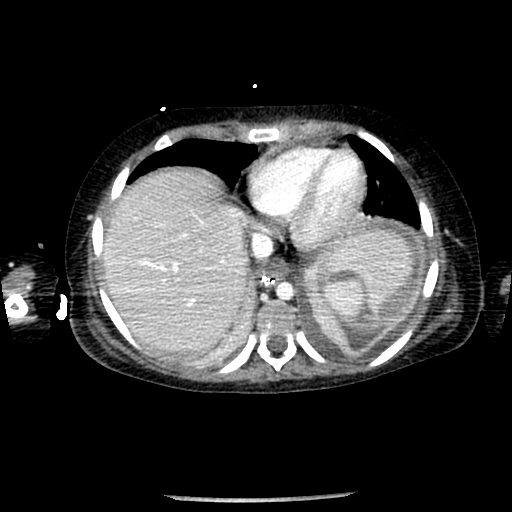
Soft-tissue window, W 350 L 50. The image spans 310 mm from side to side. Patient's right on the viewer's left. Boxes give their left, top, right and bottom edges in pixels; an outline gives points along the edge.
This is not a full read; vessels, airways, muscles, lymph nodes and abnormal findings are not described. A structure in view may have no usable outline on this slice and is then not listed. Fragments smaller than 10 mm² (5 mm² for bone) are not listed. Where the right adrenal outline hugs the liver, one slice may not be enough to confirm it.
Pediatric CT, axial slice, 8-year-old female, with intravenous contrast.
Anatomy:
| Organ or tissue | Where |
|---|---|
| Spinal canal | left=266, top=334, right=287, bottom=351 |
| Right lung | outline (190, 139) (252, 144) (256, 150) (255, 156) (239, 171) (239, 176) (232, 185) (217, 173) (199, 165) (161, 165) (135, 178) (132, 177) (136, 168) (151, 155) (182, 140) |
| Left lung | outline (349, 136) (355, 136) (374, 147) (400, 173) (417, 206) (419, 213) (417, 226) (394, 217) (372, 214) (365, 210) (368, 175) (364, 162) (350, 145) |
| Heart | outline (292, 142) (345, 146) (358, 156) (367, 176) (364, 200) (355, 222) (306, 252) (294, 245) (285, 226) (260, 214) (246, 192) (246, 180) (254, 161) (272, 146) |
| Esophagus | left=256, top=271, right=280, bottom=289 |
| Liver | outline (167, 168) (188, 168) (207, 174) (219, 185) (225, 202) (239, 210) (245, 219) (243, 242) (247, 280) (241, 303) (218, 343) (198, 355) (165, 354) (138, 342) (131, 335) (104, 282) (105, 239) (116, 205) (138, 180); outline (374, 228) (386, 228) (400, 234) (407, 242) (413, 257) (413, 266) (407, 278) (375, 312) (370, 305) (366, 284) (359, 274) (351, 270) (329, 273) (322, 273) (319, 270) (328, 254) (341, 241) |
| Spleen | left=324, top=280, right=363, bottom=318 |
| Bones | left=5, top=293, right=28, bottom=318; left=92, top=218, right=103, bottom=255; outline (100, 290) (102, 290) (106, 294) (112, 303) (115, 310) (125, 324) (135, 345) (131, 343) (123, 335) (109, 316) (103, 304); outline (126, 168) (128, 170) (128, 174) (124, 186) (120, 194) (113, 199) (111, 196) (111, 192) (114, 182) (119, 174); left=155, top=135, right=171, bottom=149; outline (250, 335) (253, 335) (255, 338) (255, 343) (247, 359) (234, 370) (228, 372) (221, 372) (221, 370) (242, 351) (248, 342); left=248, top=128, right=279, bottom=141; outline (266, 333) (266, 347) (271, 358) (278, 359) (284, 356) (284, 352) (287, 349) (288, 345) (287, 334) (291, 334) (293, 339) (296, 348) (295, 352) (280, 367) (279, 370) (276, 370) (258, 353) (257, 350) (260, 345) (260, 336); outline (298, 332) (303, 333) (308, 343) (323, 359) (323, 361) (316, 360) (305, 351) (296, 338); outline (360, 132) (368, 134) (380, 141) (388, 149) (393, 160) (388, 158) (374, 145) (362, 137) (359, 133); outline (409, 331) (410, 335) (407, 341) (391, 357) (379, 364) (371, 365) (371, 363) (385, 350); left=420, top=202, right=432, bottom=236; outline (434, 261) (437, 263) (438, 268) (437, 277) (432, 292) (428, 296) (426, 296) (423, 292) (425, 279) (430, 266) |
| Skin surface | outline (293, 104) (351, 104) (376, 110) (409, 127) (440, 156) (467, 202) (481, 258) (488, 264) (510, 258) (510, 298) (495, 330) (478, 329) (451, 351) (372, 379) (340, 387) (290, 393) (205, 393) (130, 377) (89, 356) (62, 321) (57, 321) (36, 341) (22, 341) (14, 334) (1, 302) (1, 254) (35, 252) (58, 264) (64, 253) (68, 220) (80, 185) (100, 154) (124, 131) (149, 116) (174, 108) |